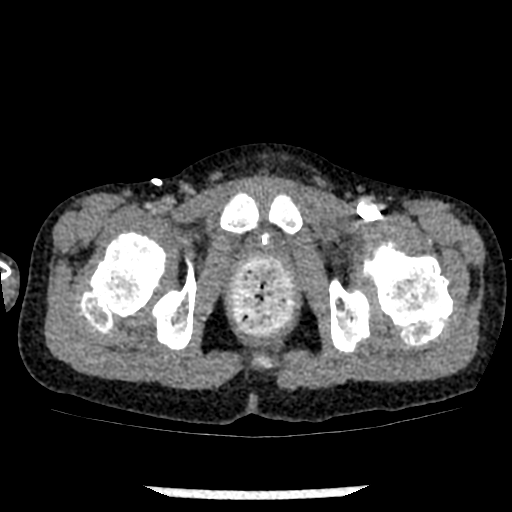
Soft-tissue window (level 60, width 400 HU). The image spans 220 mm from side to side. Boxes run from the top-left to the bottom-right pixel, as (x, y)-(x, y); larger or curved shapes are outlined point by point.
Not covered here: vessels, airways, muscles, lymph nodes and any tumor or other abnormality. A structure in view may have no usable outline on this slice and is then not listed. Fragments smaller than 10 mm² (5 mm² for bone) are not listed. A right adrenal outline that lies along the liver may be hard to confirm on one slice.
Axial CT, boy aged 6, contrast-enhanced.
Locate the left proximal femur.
Outline (386, 243) (392, 243) (405, 256) (434, 258) (439, 273) (447, 280) (446, 289) (453, 302) (451, 313) (443, 320) (441, 331) (423, 344) (409, 345) (402, 341) (402, 326) (381, 308) (376, 281) (363, 271) (364, 261) (370, 260) (373, 251).
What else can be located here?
- Rectum: outline (256, 253) (268, 253) (281, 259) (288, 267) (295, 286) (295, 306) (289, 322) (279, 332) (266, 338) (253, 337) (239, 330) (228, 308) (229, 288) (236, 268) (244, 259)
- Prostate: (249, 227)-(281, 251)
- Right proximal femur: outline (126, 233) (139, 234) (159, 245) (165, 253) (164, 269) (148, 299) (138, 309) (127, 316) (109, 311) (113, 324) (106, 334) (96, 329) (86, 318) (81, 309) (81, 299) (84, 292) (93, 289) (90, 282) (96, 268) (104, 260) (109, 245)
- Other bones: (153, 268)-(195, 349); (220, 194)-(258, 232); (269, 195)-(301, 233); (330, 281)-(369, 351)
- Outer skin contour: outline (263, 142) (303, 148) (376, 180) (451, 196) (469, 205) (485, 219) (510, 269) (511, 299) (489, 358) (477, 380) (455, 397) (411, 409) (359, 413) (317, 423) (249, 417) (224, 425) (193, 425) (146, 417) (66, 395) (43, 385) (24, 362) (15, 313) (1, 298) (1, 256) (16, 261) (24, 258) (50, 213) (75, 194) (106, 184) (158, 183) (221, 150)